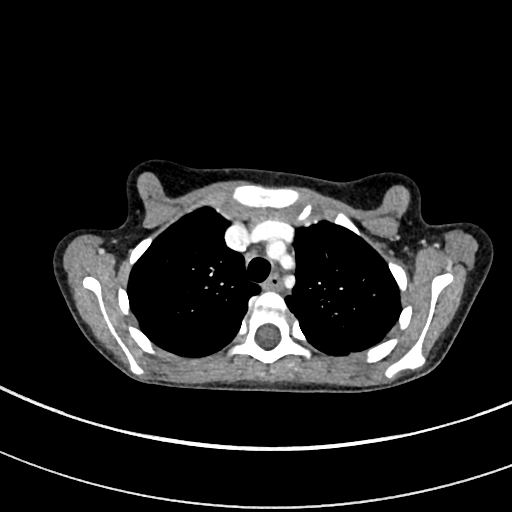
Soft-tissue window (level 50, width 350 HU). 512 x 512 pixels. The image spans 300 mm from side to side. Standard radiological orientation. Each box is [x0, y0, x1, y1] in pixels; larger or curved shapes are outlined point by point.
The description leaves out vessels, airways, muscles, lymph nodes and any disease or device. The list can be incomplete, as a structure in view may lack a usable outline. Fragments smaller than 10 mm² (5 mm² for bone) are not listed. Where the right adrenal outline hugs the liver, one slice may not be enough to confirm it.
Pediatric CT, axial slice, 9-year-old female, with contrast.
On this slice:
Right lung: outline 201,208 214,210 228,222 223,240 228,248 243,257 246,267 255,258 262,258 269,264 269,272 257,283 258,292 247,300 247,309 232,339 207,355 187,356 164,349 142,330 130,306 128,282 134,265 155,239 181,218
Spinal canal: [255, 323, 280, 348]
Esophagus: [263, 272, 284, 292]
Left lung: outline 321,221 341,226 367,243 387,265 399,292 399,315 384,336 365,349 345,355 328,354 316,348 306,338 286,303 286,297 296,284 296,230
Skeleton: outline 86,277 92,277 98,281 101,290 101,300 107,318 121,342 131,354 136,364 142,370 141,373 135,373 131,369 130,362 125,352 108,326 100,307 98,297 92,290 84,287 83,280; [118, 289, 128, 313]; outline 131,327 140,331 147,338 153,351 152,353 145,351 139,346 129,331; [130, 239, 151, 263]; outline 267,292 275,293 282,299 286,310 285,321 288,325 288,335 295,344 308,352 308,356 291,353 283,355 272,362 263,362 249,354 232,352 236,346 245,342 255,304 259,297 with a hole 266,322 274,323 280,329 281,333 281,341 275,348 269,351 260,348 253,340 256,328; [234, 186, 297, 207]; [240, 321, 246, 333]; [292, 321, 304, 339]; [299, 205, 310, 219]; [335, 214, 358, 233]; outline 392,339 396,340 396,343 386,355 376,361 368,361 368,352 372,348; outline 447,273 451,274 453,278 440,291 436,298 434,310 429,325 427,327 421,343 421,355 424,359 423,363 413,368 406,367 400,369 390,377 388,377 386,375 387,369 399,361 415,345 426,325 431,305 431,285 433,279 436,276 440,276; [389, 263, 406, 290]; [399, 306, 411, 329]
Outer skin contour: outline 156,159 201,168 255,168 338,181 384,172 401,174 416,186 421,208 430,221 463,222 480,228 492,246 491,264 442,360 428,374 402,387 378,393 350,394 181,389 143,383 112,364 81,331 56,280 54,254 63,238 76,230 106,229 119,224 127,210 126,189 131,172 143,162